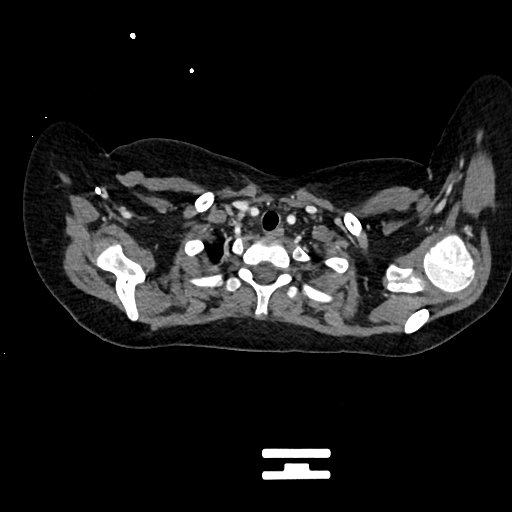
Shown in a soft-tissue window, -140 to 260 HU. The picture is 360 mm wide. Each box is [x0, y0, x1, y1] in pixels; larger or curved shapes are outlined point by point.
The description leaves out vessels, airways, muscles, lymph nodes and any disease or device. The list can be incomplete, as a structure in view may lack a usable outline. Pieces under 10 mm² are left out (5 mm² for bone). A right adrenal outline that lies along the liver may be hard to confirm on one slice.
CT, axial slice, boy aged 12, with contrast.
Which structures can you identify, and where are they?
- Right lung: [208, 245, 221, 260]
- Vertebral canal: [254, 262, 276, 282]
- Esophagus: [265, 227, 284, 236]
- Bone: outline 116,245 121,247 122,253 129,260 139,265 145,275 143,281 134,286 134,300 138,314 136,319 129,317 117,294 115,287 117,279 116,275 109,270 103,269 97,264 98,257 109,247; [185, 240, 203, 255]; [192, 275, 220, 286]; [195, 192, 213, 211]; [227, 279, 239, 289]; [232, 238, 242, 253]; outline 242,268 248,270 251,273 252,280 260,286 270,286 282,274 288,274 291,278 287,283 277,287 269,295 265,313 256,313 256,309 258,306 258,295 254,287 249,282 240,277 239,271; [244, 243, 289, 267]; [288, 287, 295, 297]; [294, 247, 308, 260]; outline 305,286 309,286 329,296 330,299 327,301 319,301 311,298 305,292; [326, 257, 348, 272]; [344, 213, 361, 235]; [387, 265, 422, 292]; outline 422,309 427,310 428,318 414,331 408,333 406,332 404,328 408,318 412,314; [424, 236, 473, 291]
- Body surface (skin): outline 486,75 495,75 510,82 510,281 485,314 435,347 395,357 345,352 242,351 192,345 124,347 106,341 80,325 50,292 34,265 24,233 24,179 36,140 56,122 78,126 105,148 150,138 178,140 270,174 297,176 353,160 426,160 464,93